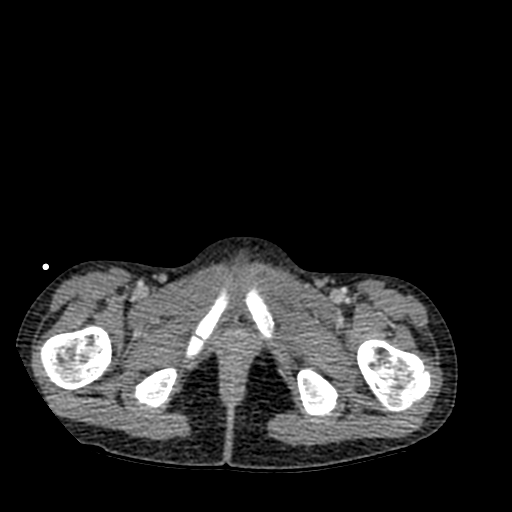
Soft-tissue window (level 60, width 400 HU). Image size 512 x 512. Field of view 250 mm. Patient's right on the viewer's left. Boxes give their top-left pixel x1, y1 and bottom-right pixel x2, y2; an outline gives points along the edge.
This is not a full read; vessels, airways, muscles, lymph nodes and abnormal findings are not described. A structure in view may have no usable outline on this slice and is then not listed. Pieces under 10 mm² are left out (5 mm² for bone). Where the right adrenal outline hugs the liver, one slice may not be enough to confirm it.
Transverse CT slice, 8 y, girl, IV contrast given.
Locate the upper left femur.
Outline [371, 339, 388, 344, 422, 360, 429, 373, 430, 382, 426, 392, 418, 401, 399, 411, 390, 411, 379, 401, 357, 362, 357, 351, 360, 345].
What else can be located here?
- Upper right femur: outline [91, 326, 103, 329, 109, 337, 112, 354, 109, 370, 77, 388, 69, 389, 56, 384, 49, 377, 44, 366, 43, 349, 46, 341, 56, 334, 77, 332]
- Remaining bones: x1=135 y1=368 x2=176 y2=407; outline [222, 294, 224, 294, 226, 301, 225, 307, 221, 312, 212, 331, 208, 337, 203, 341, 200, 349, 194, 354, 189, 354, 188, 347, 192, 337, 194, 336, 201, 340, 202, 339, 195, 332, 198, 325, 211, 310]; outline [252, 290, 255, 291, 266, 307, 273, 322, 273, 326, 271, 328, 268, 328, 270, 330, 270, 336, 268, 337, 265, 336, 257, 326, 246, 303, 246, 298, 249, 292]; x1=297 y1=369 x2=337 y2=415
- Body surface (skin): outline [236, 236, 267, 240, 311, 270, 384, 274, 404, 280, 422, 291, 442, 316, 455, 349, 455, 400, 445, 422, 424, 439, 397, 453, 340, 467, 288, 473, 181, 469, 136, 463, 114, 457, 76, 437, 46, 402, 20, 353, 20, 326, 35, 299, 58, 275, 84, 262, 120, 260, 172, 266, 189, 260, 219, 240]